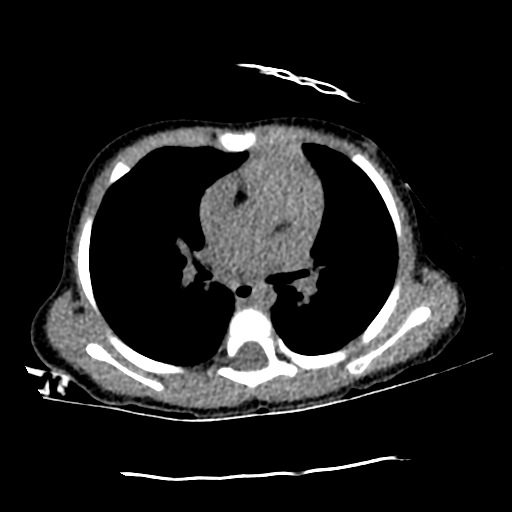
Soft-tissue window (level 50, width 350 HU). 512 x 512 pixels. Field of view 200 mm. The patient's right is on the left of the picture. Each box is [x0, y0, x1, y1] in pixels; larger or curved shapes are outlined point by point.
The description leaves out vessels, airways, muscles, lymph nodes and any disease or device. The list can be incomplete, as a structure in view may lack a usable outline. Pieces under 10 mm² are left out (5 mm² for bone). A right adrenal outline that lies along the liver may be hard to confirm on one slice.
Pediatric CT, axial slice, boy under 2 years old.
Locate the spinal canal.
At [235, 342, 266, 370].
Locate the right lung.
Outline 161,148 212,148 224,154 245,156 238,165 214,179 199,198 197,219 203,236 202,244 193,247 180,233 174,241 168,242 185,259 177,286 182,292 198,282 204,292 218,284 233,297 233,308 217,348 206,359 194,363 161,361 129,345 100,309 90,276 92,228 106,193 143,158.
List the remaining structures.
Heart: outline 284,144 302,150 322,185 321,220 304,263 268,273 229,271 218,267 208,254 199,217 204,192 240,167 255,150
Esophagus: [234, 281, 257, 305]
Left lung: outline 311,144 342,154 375,187 393,225 397,261 391,288 365,328 332,351 309,355 291,349 284,342 272,321 272,307 278,300 276,289 279,286 294,290 297,295 294,303 299,310 308,306 318,292 320,272 328,266 325,263 317,265 312,253 324,219 326,193 320,172 306,152
Skeleton: outline 89,220 90,232 88,245 88,271 94,306 88,299 82,287 78,273 77,261 82,232 84,226; outline 90,343 97,344 103,348 119,364 138,375 159,383 162,386 162,388 160,390 156,390 126,374 111,363 93,358 86,351 86,347; [110, 162, 128, 181]; outline 111,338 115,338 133,351 146,358 173,366 180,370 168,373 159,373 144,370 123,356 111,342; outline 248,309 259,312 268,321 270,327 268,337 273,343 274,355 279,361 291,364 296,368 297,370 292,376 279,374 251,387 234,381 218,372 222,368 230,368 238,372 257,371 269,365 269,359 263,347 255,340 244,341 231,356 228,353 232,320 239,312; [221, 133, 255, 150]; outline 279,340 290,352 302,356 320,356 342,352 344,354 344,357 335,363 326,366 318,368 305,368 294,362 292,358 280,348 278,342; outline 422,306 428,308 430,311 430,314 424,321 409,328 391,345 374,357 361,372 352,373 348,369 347,366 350,363 382,346 397,333 410,314 414,310; outline 358,154 372,166 387,186 394,201 399,218 399,234 396,230 393,218 386,202 375,183 369,175 354,161 353,158; outline 396,287 398,288 398,297 387,321 374,337 365,342 363,340 363,336 366,330 384,306
Outer skin contour: outline 280,116 315,118 354,130 370,140 397,169 411,195 425,248 453,279 463,298 461,324 445,349 414,369 328,405 216,421 105,405 84,394 69,377 43,367 34,349 32,326 60,275 74,201 88,167 100,151 135,128 166,120 240,122